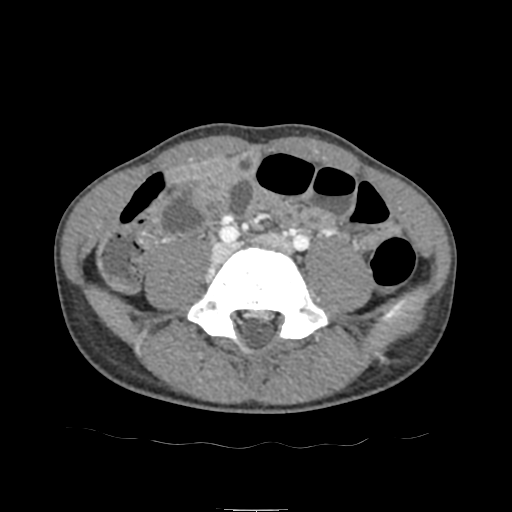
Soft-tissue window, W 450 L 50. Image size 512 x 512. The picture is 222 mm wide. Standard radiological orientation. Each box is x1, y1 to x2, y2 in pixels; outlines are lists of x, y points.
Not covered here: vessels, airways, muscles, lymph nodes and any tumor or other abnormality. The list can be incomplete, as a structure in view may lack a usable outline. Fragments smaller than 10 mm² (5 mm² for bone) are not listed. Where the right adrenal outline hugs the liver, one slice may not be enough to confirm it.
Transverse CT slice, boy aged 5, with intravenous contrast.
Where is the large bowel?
Outline [158, 168, 165, 170, 167, 186, 158, 203, 158, 236, 149, 255, 144, 280, 136, 293, 118, 293, 102, 277, 97, 262, 97, 249, 108, 225, 127, 197, 149, 173]; outline [363, 178, 374, 184, 384, 196, 417, 253, 415, 268, 408, 281, 385, 294, 374, 287, 358, 240, 341, 220, 350, 211, 358, 184].
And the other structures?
Small bowel: outline [250, 150, 294, 154, 350, 172, 356, 184, 348, 211, 338, 218, 339, 226, 320, 230, 304, 225, 281, 227, 272, 214, 263, 209, 243, 220, 237, 220, 229, 213, 222, 214, 215, 225, 186, 237, 168, 240, 161, 236, 160, 204, 170, 182, 168, 167] with a hole [284, 200, 305, 201, 309, 205, 290, 208]
Bone: outline [250, 247, 282, 253, 293, 262, 311, 301, 325, 314, 325, 325, 299, 339, 283, 338, 280, 332, 285, 317, 281, 312, 236, 309, 229, 315, 236, 336, 233, 339, 210, 335, 188, 318, 190, 309, 206, 294, 227, 259]
Body surface (skin): outline [214, 123, 250, 126, 302, 124, 327, 130, 403, 175, 433, 200, 453, 237, 455, 282, 443, 334, 431, 355, 415, 372, 383, 391, 338, 405, 291, 413, 232, 413, 189, 407, 134, 392, 111, 381, 84, 357, 66, 325, 56, 282, 55, 240, 65, 211, 82, 190, 109, 170, 180, 132]